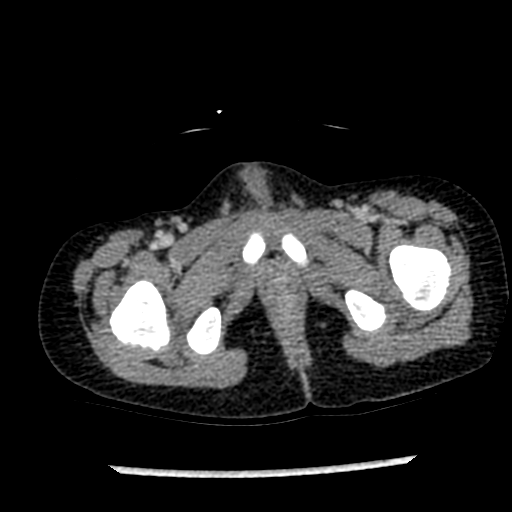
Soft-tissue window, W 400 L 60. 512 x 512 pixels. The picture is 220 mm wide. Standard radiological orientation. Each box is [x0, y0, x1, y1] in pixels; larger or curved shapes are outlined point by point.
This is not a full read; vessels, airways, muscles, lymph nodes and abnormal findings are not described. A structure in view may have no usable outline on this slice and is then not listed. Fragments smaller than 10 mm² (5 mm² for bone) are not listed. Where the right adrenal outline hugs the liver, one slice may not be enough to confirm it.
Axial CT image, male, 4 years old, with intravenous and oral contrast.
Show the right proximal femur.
Outline 140,279 153,282 158,287 165,303 168,334 164,343 155,349 139,348 124,343 112,332 109,324 110,317 126,290; 5.8 cm².
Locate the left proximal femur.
Outline 402,244 437,249 443,252 447,259 447,287 441,300 431,309 423,310 410,305 392,278 389,254 395,246; 5.7 cm².
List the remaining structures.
Prostate: [258, 258, 299, 293]; 2.3 cm²
Other bones: [187, 307, 220, 354]; [242, 233, 265, 263]; [282, 234, 306, 264]; [345, 290, 385, 331]
Skin surface: outline 251,161 280,164 331,183 429,175 447,180 474,197 490,216 510,269 510,302 494,346 484,363 447,383 388,401 339,409 306,409 259,419 205,418 129,405 95,395 63,376 48,358 38,327 42,285 62,245 78,231 97,223 177,207 190,200 222,170